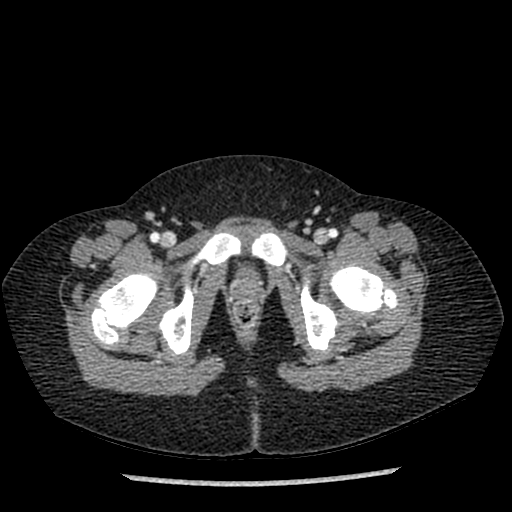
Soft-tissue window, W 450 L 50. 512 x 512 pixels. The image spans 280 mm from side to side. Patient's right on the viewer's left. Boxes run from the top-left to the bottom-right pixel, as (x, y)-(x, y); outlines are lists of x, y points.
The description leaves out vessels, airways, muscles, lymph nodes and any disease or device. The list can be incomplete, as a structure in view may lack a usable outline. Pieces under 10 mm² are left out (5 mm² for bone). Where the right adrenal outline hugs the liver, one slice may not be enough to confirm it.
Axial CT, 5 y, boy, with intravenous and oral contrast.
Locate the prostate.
At (235, 277)-(259, 294); about 1.1 cm² on this slice.
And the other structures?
- Right proximal femur: outline (136, 274) (151, 278) (155, 283) (156, 290) (142, 313) (124, 328) (117, 331) (116, 341) (106, 343) (97, 336) (94, 330) (92, 323) (93, 310) (100, 298) (108, 290) (128, 276); about 7.9 cm² on this slice
- Rectum: (232, 297)-(258, 335); about 2.4 cm² on this slice
- Left proximal femur: (332, 267)-(396, 311); about 6.0 cm² on this slice
- Other bones: (159, 289)-(193, 354); (198, 233)-(239, 264); (252, 232)-(285, 266); outline (305, 286) (308, 289) (310, 297) (315, 302) (324, 304) (333, 312) (337, 322) (334, 328) (334, 335) (329, 339) (326, 349) (322, 350) (313, 348) (307, 339) (307, 334) (305, 332) (305, 319) (300, 301) (301, 293)
- Outer skin contour: outline (236, 154) (279, 156) (310, 164) (360, 192) (425, 208) (446, 221) (465, 239) (485, 268) (501, 307) (501, 324) (495, 344) (479, 379) (469, 392) (375, 439) (302, 457) (257, 453) (221, 458) (167, 455) (102, 437) (69, 423) (54, 412) (22, 359) (1, 298) (1, 279) (15, 259) (39, 233) (63, 218) (117, 204) (154, 177) (176, 166)